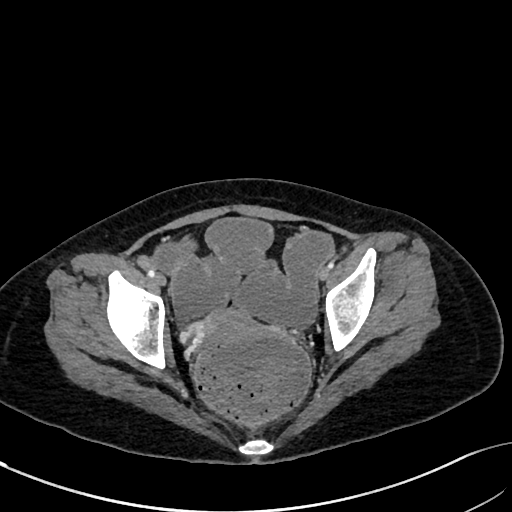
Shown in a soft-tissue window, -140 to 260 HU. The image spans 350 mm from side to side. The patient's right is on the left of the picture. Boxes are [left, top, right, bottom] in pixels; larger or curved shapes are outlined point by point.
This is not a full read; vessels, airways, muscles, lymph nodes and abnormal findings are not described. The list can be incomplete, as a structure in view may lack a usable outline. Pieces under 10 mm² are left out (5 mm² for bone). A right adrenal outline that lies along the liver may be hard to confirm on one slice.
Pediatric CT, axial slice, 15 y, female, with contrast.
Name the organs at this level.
Large intestine, rectum, uterus and cervix and gonad (ovary).
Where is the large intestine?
Outline 227,217 254,218 270,224 275,237 266,249 265,257 273,258 281,268 282,250 291,234 318,230 333,238 334,253 318,271 318,316 311,325 283,328 261,321 238,307 223,306 194,319 184,330 177,326 168,277 154,263 154,250 160,244 191,234 199,244 196,255 200,258 209,254 212,250 204,240 205,232 210,224.
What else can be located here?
Rectum: outline 270,329 284,332 302,345 311,365 309,387 304,397 279,417 254,426 242,425 224,417 201,399 190,375 190,357 201,341 226,342
Uterus and cervix: [187, 308, 266, 340]
Gonad (ovary): [185, 336, 194, 345]
Bones: outline 115,270 132,285 160,297 163,302 162,342 165,365 162,368 133,355 110,326 107,316 108,277; [240, 440, 272, 453]; outline 369,248 375,251 373,299 368,314 357,333 344,347 336,350 326,314 326,296 331,289 356,269
Skin surface: outline 232,178 267,178 312,186 406,214 437,233 475,270 499,314 503,355 492,383 475,397 427,421 271,465 190,463 129,453 82,439 0,404 1,283 74,234 145,198 187,184